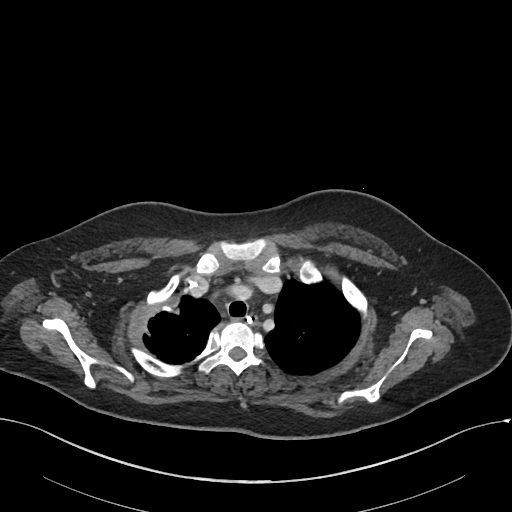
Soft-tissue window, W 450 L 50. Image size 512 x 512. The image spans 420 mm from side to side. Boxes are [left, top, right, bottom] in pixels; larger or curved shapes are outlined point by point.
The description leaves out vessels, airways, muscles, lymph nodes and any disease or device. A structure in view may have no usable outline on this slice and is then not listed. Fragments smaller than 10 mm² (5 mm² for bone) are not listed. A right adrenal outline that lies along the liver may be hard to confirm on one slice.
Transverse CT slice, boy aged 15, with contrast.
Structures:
[{"structure": "vertebral canal", "location": ["[229, 347, 245, 360]"]},
{"structure": "right lung", "location": ["outline 184,296 189,296 194,300 206,300 217,311 219,320 209,330 205,346 192,359 182,363 169,363 151,351 146,346 144,338 152,335 148,325 156,315 163,312 176,316 180,314 180,303"]},
{"structure": "left lung", "location": ["outline 287,280 308,286 325,282 340,292 359,316 359,333 350,349 336,363 315,373 288,373 272,358 264,341 276,325 274,311"]},
{"structure": "esophagus", "location": ["[243, 313, 261, 329]"]},
{"structure": "bone", "location": ["outline 55,318 58,318 65,323 74,343 85,354 90,357 92,357 95,354 102,355 101,357 104,358 110,364 115,364 123,368 131,375 132,379 130,379 124,373 110,365 102,366 99,363 93,362 89,365 89,373 95,385 93,387 87,385 85,383 86,375 82,364 78,357 70,348 62,333 56,329 48,329 43,325 44,320 52,320", "outline 134,349 139,350 164,364 178,367 178,372 170,376 161,376 151,373 145,369 136,359 133,352", "outline 174,276 178,277 178,283 170,295 162,301 149,303 147,300 148,295 151,292 157,293 161,291", "[197, 254, 218, 273]", "outline 238,322 248,327 254,335 260,335 262,346 260,347 255,344 253,346 253,355 260,360 260,362 258,364 250,364 238,374 226,364 221,363 215,365 208,371 201,369 201,364 208,358 214,356 221,349 219,346 208,354 197,358 206,348 210,334 217,333 220,337 225,327 with a hole 236,345 239,345 247,352 247,355 238,362 234,361 228,355 228,352", "[222, 240, 265, 257]", "[263, 256, 279, 272]", "[300, 262, 321, 283]", "outline 418,328 429,330 432,333 431,336 429,338 417,337 412,341 402,360 395,365 380,384 378,388 379,396 374,401 369,401 362,395 352,395 340,401 340,398 344,392 364,390 377,383 388,369 400,358 406,348 406,344 409,341 411,333", "outline 344,278 348,280 364,297 367,303 365,311 353,305 344,295 342,290 342,281"]},
{"structure": "body surface (skin)", "location": ["outline 332,188 363,192 387,202 489,275 511,305 510,352 494,369 394,421 319,439 266,439 233,431 200,431 129,421 87,409 48,387 0,370 2,256 125,204 165,202 206,213 247,213"]}]